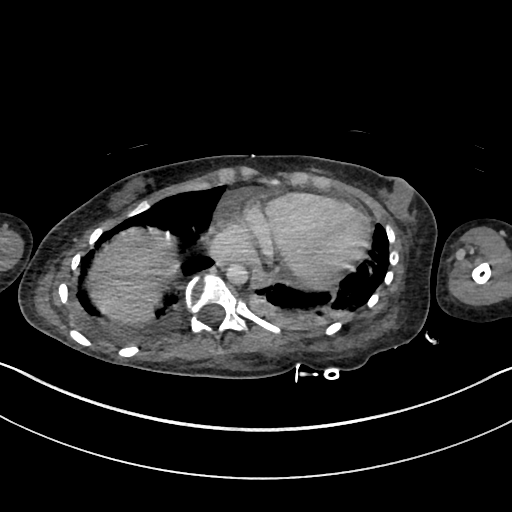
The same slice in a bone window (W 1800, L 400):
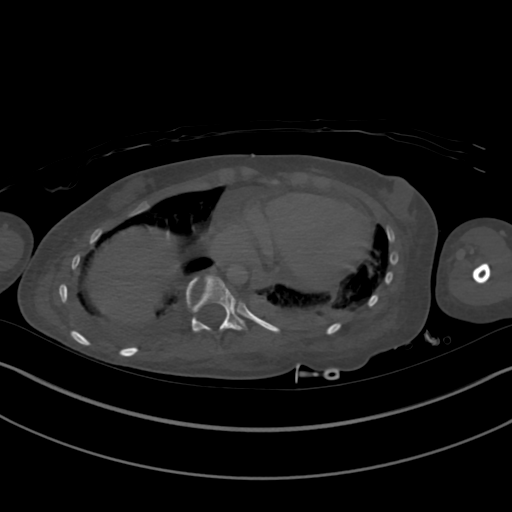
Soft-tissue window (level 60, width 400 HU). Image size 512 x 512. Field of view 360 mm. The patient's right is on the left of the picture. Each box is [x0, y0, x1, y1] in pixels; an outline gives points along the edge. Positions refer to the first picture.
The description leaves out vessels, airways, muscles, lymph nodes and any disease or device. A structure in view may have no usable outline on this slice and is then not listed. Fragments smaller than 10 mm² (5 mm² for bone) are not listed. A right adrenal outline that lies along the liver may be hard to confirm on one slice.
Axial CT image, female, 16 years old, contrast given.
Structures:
| Label | Position |
|---|---|
| Spinal canal | [199, 304, 225, 325] |
| Right lung | outline 219,186 223,190 209,215 208,221 202,227 198,225 191,226 193,236 191,240 173,233 169,229 146,223 130,225 122,229 119,228 123,222 149,210 165,198 185,192 211,190; [184, 256, 212, 273]; 14.5 cm² |
| Left lung | outline 377,226 380,226 383,229 387,237 387,267 385,269 385,274 377,281 377,286 362,303 358,304 352,302 349,305 342,306 340,304 343,298 342,282 351,274 354,274 360,265 365,265 367,268 367,275 369,277 374,274 374,267 378,263 372,259 371,252 373,249 372,245 374,242 374,232; 8.1 cm² |
| Heart | outline 241,184 317,192 356,204 366,212 371,223 371,236 364,255 348,273 323,286 304,283 280,267 218,264 208,250 212,220 224,194; 61.9 cm² |
| Esophagus | [250, 273, 270, 289]; 1.4 cm² |
| Right breast | outline 139,177 152,178 153,182 146,183 145,190 143,193 124,208 118,211 111,210 108,207 108,201 110,197 114,194 119,193 126,183; 3.8 cm² |
| Left breast | outline 397,179 404,181 413,189 413,194 407,206 407,212 410,216 413,210 416,210 416,213 414,222 410,224 403,223 395,216 382,202 378,195 378,191 383,188 390,194 393,191 394,181; 4.9 cm² |
| Liver | outline 135,227 171,233 179,255 176,277 161,295 154,319 142,326 126,325 107,317 95,305 87,288 88,272 98,252 111,239; 33.9 cm² |
| Bones | [59, 284, 67, 302]; [70, 330, 89, 345]; [71, 254, 79, 269]; [89, 229, 101, 243]; [119, 347, 137, 356]; [130, 203, 148, 215]; outline 207,275 213,275 223,282 234,297 234,306 236,308 238,306 238,302 242,302 254,315 276,326 279,331 273,332 266,329 238,312 235,314 243,321 245,326 239,330 232,328 225,328 221,330 219,327 226,316 226,311 221,304 211,299 204,303 197,311 193,311 186,301 186,288 188,284 197,277 197,280 192,286 190,292 190,305 193,306 198,302 204,292 206,284 205,277; [191, 317, 210, 331]; [326, 323, 340, 334]; [368, 294, 377, 306]; [385, 272, 392, 283]; [386, 227, 394, 241]; [390, 252, 397, 264]; [472, 263, 490, 284] |
| Skin surface | outline 230,154 300,155 337,160 399,178 414,188 429,206 436,224 429,277 430,299 421,331 406,343 382,351 359,367 343,373 333,367 315,369 302,362 293,365 286,373 253,379 169,375 102,361 49,337 26,320 12,288 1,290 1,213 15,216 35,237 40,238 79,206 127,176 176,162; outline 483,218 511,225 511,317 478,322 455,317 441,309 437,301 436,270 450,234 467,222 |